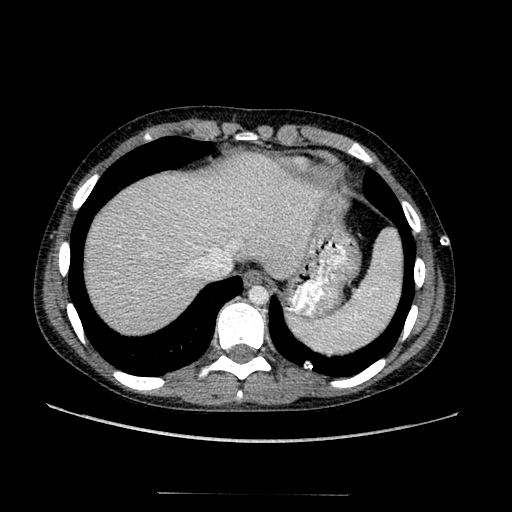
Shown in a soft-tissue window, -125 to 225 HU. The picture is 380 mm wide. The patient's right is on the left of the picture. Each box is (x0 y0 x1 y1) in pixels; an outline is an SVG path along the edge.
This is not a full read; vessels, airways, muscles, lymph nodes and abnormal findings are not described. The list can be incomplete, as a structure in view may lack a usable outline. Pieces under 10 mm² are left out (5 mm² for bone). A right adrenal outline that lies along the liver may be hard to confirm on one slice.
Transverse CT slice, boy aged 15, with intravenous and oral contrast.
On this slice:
[{"structure": "right lung", "location": ["outline M169 136L209 142L211 146L182 165L148 173L120 186L93 214L81 251V277L89 305L120 338H144L175 322L209 284L235 276L240 278L242 289L217 310L211 338L198 357L176 369H166L159 375H137L103 357L102 349H97L86 334L70 294V238L80 209L102 175L133 150Z"]},
{"structure": "liver", "location": ["outline M243 151L264 154L290 174L331 188L323 196L297 266L288 276L278 278L257 261L242 260L223 247H215L204 257L205 283L174 319L144 334H124L114 330L91 303L85 280V247L96 215L115 195L146 177L165 170H195Z"]},
{"structure": "spinal canal", "location": ["(227 344 255 364)"]},
{"structure": "esophagus", "location": ["(243 270 262 287)"]},
{"structure": "left lung", "location": ["outline M368 171L378 175L389 187L409 227L415 245L413 296L401 330L386 353L355 373L328 375L314 370V364L307 356L301 363H296L278 350L270 334V302L273 298L277 301L283 323L290 334L312 353L328 360L355 354L386 331L400 305L404 289V244L398 226L364 192V177Z"]},
{"structure": "spleen", "location": ["outline M386 226H393L397 230L402 252L401 290L388 324L374 339L348 353L324 355L309 348L292 334L285 312L307 320L326 318L337 312L366 276L372 262L374 242Z"]},
{"structure": "stomach", "location": ["outline M336 192L349 197L344 223L359 247V266L343 288L344 300L340 307L321 317H305L293 313L287 307L286 287L306 256L324 205Z"]},
{"structure": "skeleton", "location": ["(59 243 69 274)", "outline M68 304H71L73 306L79 318L83 333V341L79 338L70 321L67 312Z", "outline M95 175L97 177L96 180L88 195L84 201L78 207L75 208L73 206V201L78 190L90 178Z", "outline M116 372H121L137 377L159 378L163 381V383L157 388L139 390L131 388L119 381L114 375Z", "outline M222 355L238 364L247 363L252 359L261 356L269 365L270 368L268 370H254L242 379L231 372L221 369H208L204 374H201L203 370L207 369Z", "(218 303 263 348)", "(237 134 256 139)", "(237 391 241 396)", "outline M379 360H383L385 362L383 367L377 373L365 381L349 387H336L332 384V382L345 380L356 376Z", "outline M354 144H357L366 153L370 158V161L361 159L349 151Z", "outline M403 202L408 203L416 213L420 222L419 231H416L409 224L404 212L402 203Z", "outline M413 306L417 308L416 319L407 336L403 338L405 322Z", "(414 259 425 286)"]},
{"structure": "outer skin contour", "location": ["outline M180 106L285 108L328 114L371 131L405 161L425 189L447 235L455 274L453 312L447 333L433 359L418 374L385 393L333 409L297 413H192L148 407L119 397L83 376L50 346L40 330L34 309V274L44 232L66 184L90 151L116 129L144 114Z"]}]